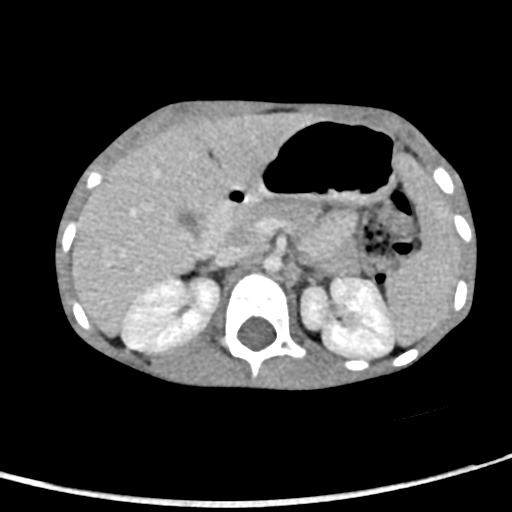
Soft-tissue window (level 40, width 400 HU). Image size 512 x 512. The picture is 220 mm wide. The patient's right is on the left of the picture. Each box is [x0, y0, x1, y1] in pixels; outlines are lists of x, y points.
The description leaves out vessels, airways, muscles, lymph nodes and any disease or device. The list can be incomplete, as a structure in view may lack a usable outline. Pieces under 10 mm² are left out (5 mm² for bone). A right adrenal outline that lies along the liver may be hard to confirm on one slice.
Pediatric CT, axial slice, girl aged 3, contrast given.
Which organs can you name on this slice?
Liver, right kidney, gallbladder, duodenum, pancreas, vertebral canal, stomach, small bowel, left kidney, large bowel and spleen.
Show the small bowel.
Outline 340,208 352,208 358,212 356,248 362,270 360,275 333,277 321,273 305,263 295,248 296,236 310,228 326,212.
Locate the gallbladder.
At [175, 210, 199, 228].
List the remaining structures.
- Liver: outline 280,113 320,117 286,134 250,180 225,187 205,211 178,209 174,213 176,225 191,232 195,238 194,264 181,273 146,285 130,302 117,334 110,337 102,332 78,298 73,277 73,253 80,216 105,176 130,152 170,128 214,118
- Right kidney: outline 197,277 207,277 219,288 217,305 197,335 164,352 141,351 125,343 121,333 122,324 140,292 166,278 189,282
- Duodenum: outline 238,184 247,187 250,193 249,200 234,211 227,232 218,248 209,257 199,258 196,255 196,245 200,227 208,210 224,190
- Pancreas: outline 252,202 312,204 319,208 319,214 302,232 290,226 281,217 267,216 262,218 255,226 255,230 267,238 266,241 251,242 230,238 229,231 236,212
- Vertebral canal: [239, 319, 274, 350]
- Stomach: outline 322,119 366,124 393,136 396,149 391,189 381,199 363,205 339,205 299,197 263,197 254,192 251,185 255,176 279,144 298,128
- Left kidney: outline 341,276 367,280 381,295 394,338 386,354 372,359 345,357 325,345 320,329 310,329 304,324 300,310 303,291 308,286 318,285 331,300 330,283
- Large bowel: outline 397,188 406,194 414,210 417,225 416,249 398,268 391,271 384,283 379,286 361,266 358,245 360,228 366,209
- Spleen: outline 400,152 409,154 418,163 447,202 461,249 453,297 445,315 428,333 405,346 399,345 396,338 386,286 388,277 416,254 422,244 416,210 396,170
- Bone: [62, 223, 75, 250]; [73, 303, 88, 328]; [88, 172, 100, 187]; outline 252,274 266,277 280,288 285,297 289,336 305,352 300,357 287,353 267,357 260,363 255,375 250,363 246,359 233,355 225,342 226,315 232,292 242,279 with a hole 251,315 261,315 266,318 272,323 277,333 275,341 259,352 248,349 236,338 238,328; [346, 360, 367, 370]; [394, 349, 417, 365]; [434, 168, 453, 193]; [454, 215, 470, 241]; [454, 281, 466, 309]
- Body surface (skin): outline 198,99 371,107 396,114 412,124 453,167 471,209 476,235 476,274 472,300 462,320 421,358 401,370 356,383 312,390 200,387 173,383 124,365 89,345 65,314 56,278 56,235 68,199 89,164 127,128 163,106